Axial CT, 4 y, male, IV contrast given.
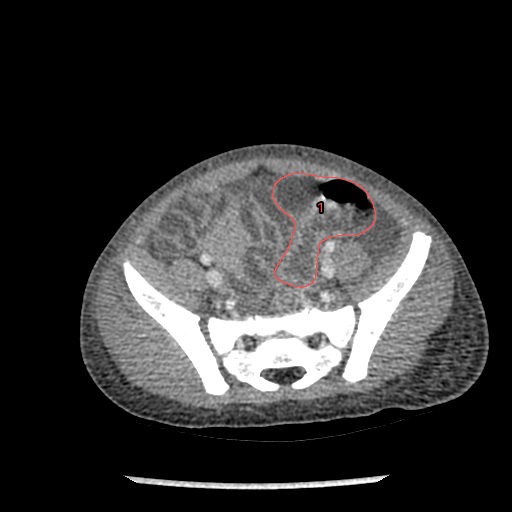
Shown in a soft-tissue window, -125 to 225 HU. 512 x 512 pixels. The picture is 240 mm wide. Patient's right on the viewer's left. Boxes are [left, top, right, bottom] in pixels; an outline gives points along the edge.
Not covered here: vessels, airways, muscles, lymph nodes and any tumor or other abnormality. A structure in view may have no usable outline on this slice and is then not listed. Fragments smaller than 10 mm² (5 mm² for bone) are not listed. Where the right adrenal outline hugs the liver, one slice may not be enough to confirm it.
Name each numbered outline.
1: large intestine
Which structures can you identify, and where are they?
Large intestine: outline 291,173 355,182 367,192 375,211 373,224 363,233 331,236 319,244 315,279 302,287 290,285 274,276 295,224 274,201 273,187 280,178
Bones: outline 126,262 155,290 199,317 197,322 199,330 228,386 222,394 206,391 196,368 180,345 138,303 126,281 124,272; outline 346,306 351,306 355,322 349,339 342,347 333,344 322,331 300,337 283,329 268,335 243,333 233,343 232,350 250,353 272,338 297,338 311,350 317,351 329,345 338,350 338,362 302,388 292,386 306,373 305,368 299,365 262,369 259,375 276,384 278,387 274,390 262,391 240,380 224,365 223,359 229,352 217,351 208,329 210,318 244,321 256,316 282,317 306,307 325,312; outline 416,232 429,236 431,240 421,271 399,301 373,347 365,376 351,382 343,374 361,314 358,304 379,291 394,275 405,259
Skin surface: outline 269,143 310,146 355,161 400,186 441,224 471,275 487,321 485,364 466,391 432,407 385,411 353,419 265,428 196,429 132,415 113,403 95,384 80,350 80,311 90,272 113,234 147,196 184,169 227,150